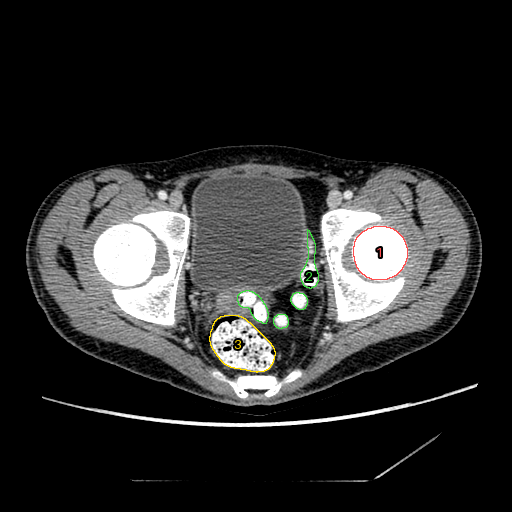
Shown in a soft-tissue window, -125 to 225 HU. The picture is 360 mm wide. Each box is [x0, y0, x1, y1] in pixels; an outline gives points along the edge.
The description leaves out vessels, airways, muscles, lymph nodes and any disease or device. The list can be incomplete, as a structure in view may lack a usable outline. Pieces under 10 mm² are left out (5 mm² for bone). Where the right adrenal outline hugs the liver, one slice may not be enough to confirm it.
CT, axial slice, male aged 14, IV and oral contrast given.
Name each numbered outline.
1: left proximal femur
2: large intestine
3: rectum
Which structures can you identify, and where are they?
Right proximal femur: outline 121,223 131,223 141,227 151,236 155,245 149,275 132,285 116,285 109,281 100,272 94,259 94,247 98,238 107,229
Urinary bladder: outline 229,175 281,179 290,183 299,195 305,228 305,261 292,278 278,287 213,290 200,287 192,280 194,193 204,180
Rectum: outline 224,315 238,315 245,318 271,343 275,355 268,369 256,372 234,368 224,364 219,359 210,345 209,336 214,321
Large intestine: outline 245,290 249,290 257,294 265,304 268,312 266,323 262,323 256,320 247,307 242,307 238,304 237,295; [273, 314, 288, 328]; [290, 292, 307, 309]; outline 307,229 309,230 315,243 314,263 318,273 318,281 316,285 311,288 304,286 300,279 300,272 304,267 308,257
Left proximal femur: [353, 226, 407, 279]
Other bones: outline 156,211 172,211 189,218 186,252 177,281 174,321 169,325 146,321 125,312 112,293 115,288 129,289 144,286 153,277 158,276 161,269 165,270 169,265 165,263 169,260 164,242 147,226 133,219 139,214; [229, 376, 281, 398]; [286, 371, 300, 382]; outline 336,209 370,211 380,217 380,220 365,224 351,235 341,253 342,267 367,282 394,281 401,277 404,280 401,289 383,309 363,318 348,321 338,319 333,282 327,268 327,257 322,249 324,246 322,218
Skin surface: outline 254,144 289,146 346,160 408,164 430,170 449,181 471,208 481,240 477,284 457,323 428,347 386,367 320,393 258,410 209,401 105,363 73,346 53,328 34,295 26,267 26,244 32,221 53,189 68,178 95,168 169,160 210,148